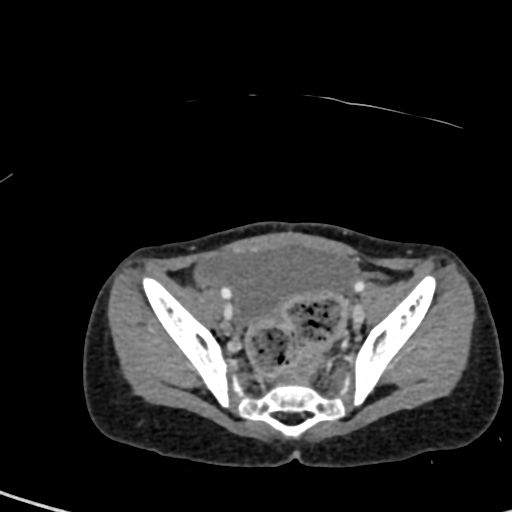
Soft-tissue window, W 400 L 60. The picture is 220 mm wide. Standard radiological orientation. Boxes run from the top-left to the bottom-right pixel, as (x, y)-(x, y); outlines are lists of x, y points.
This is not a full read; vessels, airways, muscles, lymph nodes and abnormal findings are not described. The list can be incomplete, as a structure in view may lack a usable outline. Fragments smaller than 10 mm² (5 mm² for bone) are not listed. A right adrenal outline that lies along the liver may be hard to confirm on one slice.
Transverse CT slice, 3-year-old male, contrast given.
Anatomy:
| Label | Position |
|---|---|
| Urinary bladder | outline (286, 242) (319, 246) (349, 259) (355, 274) (352, 285) (355, 299) (322, 292) (286, 301) (268, 317) (243, 323) (236, 316) (234, 297) (228, 286) (206, 286) (194, 279) (198, 262) (208, 254) (232, 249) (268, 248) |
| Rectum | outline (267, 321) (284, 326) (289, 331) (294, 344) (300, 350) (319, 357) (319, 367) (311, 378) (306, 379) (295, 374) (268, 378) (261, 376) (255, 370) (245, 348) (245, 336) (250, 326) |
| Large intestine | outline (321, 294) (339, 297) (345, 304) (347, 320) (337, 341) (326, 351) (316, 353) (300, 348) (294, 341) (290, 329) (276, 320) (274, 315) (285, 304) |
| Bones | outline (145, 278) (155, 280) (160, 284) (211, 334) (219, 346) (221, 357) (226, 365) (227, 406) (221, 404) (162, 325) (144, 289); outline (283, 386) (309, 388) (325, 400) (333, 401) (338, 399) (343, 406) (343, 414) (333, 419) (320, 420) (297, 435) (287, 435) (266, 421) (251, 419) (241, 414) (239, 406) (244, 399) (260, 400) (274, 389) with a hole (279, 409) (307, 409) (313, 411) (316, 415) (297, 426) (285, 426) (269, 416) (273, 411); outline (427, 276) (434, 279) (435, 286) (424, 316) (388, 362) (363, 400) (355, 404) (355, 366) (362, 346) (370, 332) |
| Skin surface | outline (264, 221) (332, 224) (381, 238) (439, 246) (458, 257) (481, 286) (499, 339) (504, 384) (499, 407) (489, 426) (473, 441) (456, 449) (386, 464) (335, 469) (296, 465) (262, 469) (212, 466) (151, 453) (105, 435) (89, 414) (82, 366) (88, 321) (107, 278) (125, 258) (142, 248) |